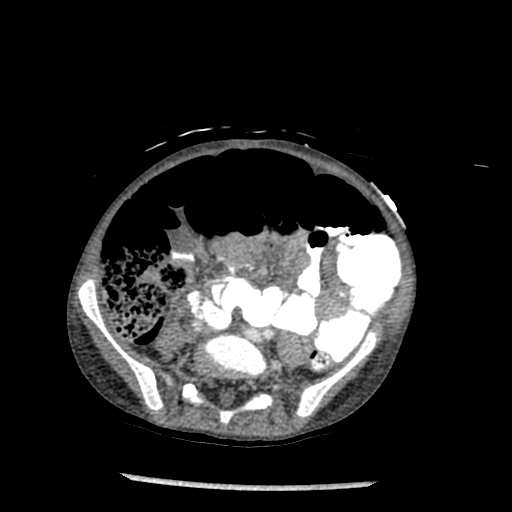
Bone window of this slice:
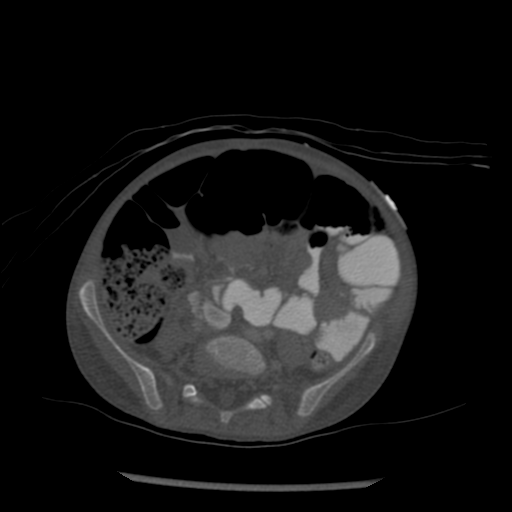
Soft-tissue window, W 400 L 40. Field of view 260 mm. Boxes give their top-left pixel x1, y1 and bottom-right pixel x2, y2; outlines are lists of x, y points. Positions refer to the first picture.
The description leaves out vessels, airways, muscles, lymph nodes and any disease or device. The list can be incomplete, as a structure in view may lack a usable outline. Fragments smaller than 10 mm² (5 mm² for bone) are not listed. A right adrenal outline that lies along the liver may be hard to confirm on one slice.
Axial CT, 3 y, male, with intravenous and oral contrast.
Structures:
Large intestine: outline [246, 148, 276, 150, 303, 160, 318, 173, 336, 172, 345, 176, 374, 203, 383, 229, 376, 235, 349, 238, 342, 237, 338, 231, 285, 237, 270, 234, 265, 226, 251, 235, 229, 232, 208, 235, 196, 231, 184, 216, 179, 216, 181, 229, 169, 235, 166, 262, 184, 275, 183, 283, 167, 300, 151, 342, 132, 344, 123, 341, 106, 315, 99, 273, 100, 245, 108, 222, 142, 184, 158, 173, 198, 156]; x1=287 y1=341 x2=328 y2=372
Small intestine: outline [261, 234, 283, 239, 303, 236, 312, 239, 336, 236, 343, 240, 388, 237, 397, 248, 399, 280, 387, 303, 342, 359, 330, 357, 296, 331, 275, 325, 250, 325, 237, 307, 232, 311, 227, 326, 219, 333, 176, 351, 162, 353, 156, 341, 168, 321, 175, 296, 193, 280, 189, 265, 197, 257, 205, 259, 226, 235, 253, 238]
Skeleton: outline [89, 280, 93, 282, 96, 305, 106, 331, 129, 357, 149, 368, 153, 373, 155, 379, 155, 388, 161, 402, 161, 406, 158, 409, 153, 409, 146, 403, 140, 383, 131, 365, 84, 310, 78, 292, 80, 288]; x1=183 y1=384 x2=199 y2=402; x1=206 y1=336 x2=265 y2=374; x1=221 y1=412 x2=231 y2=422; x1=246 y1=394 x2=271 y2=409; outline [369, 333, 375, 335, 375, 343, 371, 350, 327, 389, 309, 414, 305, 416, 299, 415, 297, 412, 300, 407, 302, 394, 304, 391, 307, 388, 333, 376, 344, 368, 359, 351]
Outer skin contour: outline [216, 141, 291, 142, 324, 152, 383, 194, 394, 207, 407, 234, 415, 262, 416, 293, 397, 355, 382, 383, 359, 408, 322, 429, 282, 440, 234, 441, 158, 427, 124, 412, 101, 396, 82, 373, 72, 352, 67, 327, 68, 294, 76, 266, 95, 232, 127, 194, 158, 165, 183, 150]